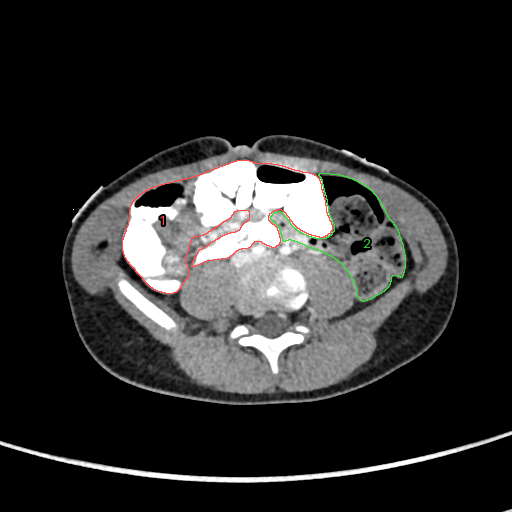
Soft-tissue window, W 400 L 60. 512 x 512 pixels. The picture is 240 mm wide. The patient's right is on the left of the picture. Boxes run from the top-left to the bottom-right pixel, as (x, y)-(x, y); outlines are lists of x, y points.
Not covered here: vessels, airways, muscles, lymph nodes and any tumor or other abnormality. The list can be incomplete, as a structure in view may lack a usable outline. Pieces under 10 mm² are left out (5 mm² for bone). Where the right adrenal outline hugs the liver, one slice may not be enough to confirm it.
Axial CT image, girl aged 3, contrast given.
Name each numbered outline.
1: small intestine
2: large intestine
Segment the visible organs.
- Small intestine: outline (236, 160) (278, 164) (316, 175) (321, 183) (332, 230) (323, 237) (308, 234) (277, 209) (269, 214) (268, 219) (277, 227) (278, 245) (271, 247) (255, 241) (250, 247) (239, 249) (227, 258) (192, 266) (199, 249) (224, 234) (238, 230) (249, 218) (247, 210) (238, 210) (207, 233) (191, 239) (185, 257) (189, 275) (176, 292) (153, 289) (129, 264) (122, 251) (132, 201) (151, 187) (189, 178); 34.8 cm²
- Large intestine: outline (319, 173) (347, 176) (367, 186) (380, 200) (399, 232) (405, 255) (403, 275) (393, 275) (389, 286) (370, 299) (359, 299) (351, 277) (340, 262) (296, 241) (283, 241) (278, 226) (270, 219) (274, 212) (280, 211) (304, 234) (315, 238) (330, 235) (334, 225); 17.0 cm²
- Bones: outline (121, 281) (125, 281) (142, 296) (166, 314) (173, 321) (174, 325) (170, 328) (163, 327) (146, 315) (122, 292) (119, 286); outline (240, 326) (244, 327) (249, 335) (256, 334) (269, 339) (277, 338) (287, 332) (300, 334) (303, 338) (299, 343) (289, 345) (279, 353) (277, 358) (277, 369) (274, 371) (266, 356) (259, 349) (251, 345) (244, 345) (240, 342) (240, 340) (237, 337) (233, 336) (233, 331); (266, 268)-(304, 296); (288, 294)-(305, 308); (298, 327)-(306, 331)
- Skin surface: outline (277, 135) (314, 140) (360, 156) (413, 186) (440, 210) (453, 234) (458, 256) (456, 298) (441, 334) (419, 356) (380, 379) (347, 393) (315, 401) (265, 405) (195, 401) (149, 391) (111, 374) (94, 359) (82, 342) (66, 293) (63, 251) (78, 210) (98, 189) (147, 158) (177, 144) (203, 137) (248, 143)